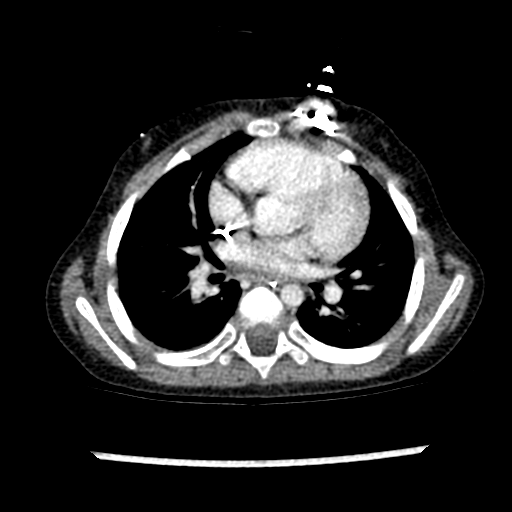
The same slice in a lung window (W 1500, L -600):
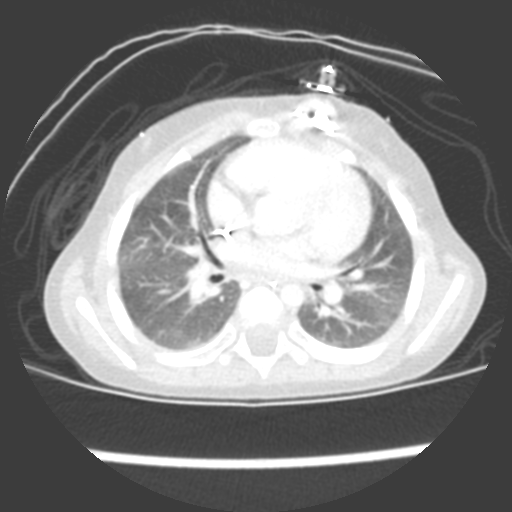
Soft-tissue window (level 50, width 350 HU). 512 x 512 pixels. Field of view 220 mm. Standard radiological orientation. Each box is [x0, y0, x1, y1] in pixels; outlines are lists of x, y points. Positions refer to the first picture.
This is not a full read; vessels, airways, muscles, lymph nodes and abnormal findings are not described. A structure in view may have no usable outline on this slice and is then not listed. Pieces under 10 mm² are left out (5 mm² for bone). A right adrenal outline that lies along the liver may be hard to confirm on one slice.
Axial CT, male, 2 years old, with intravenous contrast.
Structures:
Right lung: outline 237,134 245,136 247,142 225,157 209,181 206,208 211,227 205,229 201,225 191,197 188,204 190,223 200,233 201,239 192,244 186,243 180,249 197,258 185,274 187,282 184,288 192,306 217,296 230,282 237,284 239,295 233,311 215,334 182,348 166,347 146,336 124,305 119,278 120,243 134,209 160,179 208,148; area 25.9 cm². The heart is at outline 276,138 305,142 337,158 359,176 368,195 369,219 360,239 338,259 306,273 280,275 240,263 221,242 210,214 210,188 221,166 242,148; area 31.7 cm². Vertebral canal at [248, 326, 276, 351]. Esophagus: [265, 276, 282, 291]. Left lung: outline 371,183 376,184 388,198 409,237 411,273 405,295 395,308 396,315 383,323 385,330 365,343 343,345 335,339 330,341 323,335 307,331 298,313 302,307 310,306 319,319 334,318 339,321 348,334 352,332 348,324 358,328 370,325 352,317 342,301 354,292 364,292 377,298 376,290 387,286 364,281 363,278 368,269 386,266 390,260 388,257 377,263 370,263 362,256 356,261 350,258 364,242 372,222; area 12.4 cm². Bone at outline 79,297 82,297 87,301 95,315 97,322 109,339 132,360 135,365 133,368 127,366 122,361 92,323 79,311 76,306 76,301; outline 133,194 136,194 136,196 131,206 128,220 119,239 114,254 114,259 111,263 107,258 106,252 110,230 118,212; outline 109,285 112,286 125,311 132,327 132,333 135,341 130,340 123,334 113,318 108,303 107,295; outline 227,324 230,324 233,327 235,330 235,336 233,340 224,347 211,361 199,365 175,366 162,363 158,360 157,354 181,353 202,348 219,336 225,329; [166, 149, 189, 169]; outline 281,332 284,334 286,339 291,344 306,354 307,358 303,363 299,363 295,359 292,354 293,350 290,349 283,352 275,359 269,367 265,376 263,377 260,371 237,351 233,351 231,353 232,355 228,363 222,363 220,361 220,356 227,351 231,350 238,342 242,334 249,349 249,354 252,357 268,358 274,356 276,354 278,337; [240, 287, 281, 323]; [246, 118, 278, 139]; outline 294,322 296,322 306,334 327,346 341,349 363,348 380,344 383,344 384,346 378,355 373,359 365,362 335,363 325,361 312,355 290,335 290,326; [337, 150, 353, 162]; outline 389,183 391,183 398,192 405,198 413,211 417,230 414,234 407,227 394,203 389,191; outline 420,258 423,260 424,274 422,291 418,305 411,318 407,321 405,313 406,303 410,291 414,269; outline 458,275 462,276 463,280 457,294 445,309 422,344 416,350 411,352 409,350 410,346 434,318 447,292. Body surface (skin) at outline 318,90 327,90 372,112 395,132 425,169 448,221 475,257 483,277 483,293 473,320 454,348 430,370 405,381 358,391 303,397 226,399 160,395 111,385 90,374 52,329 46,310 46,287 56,262 85,222 122,153 156,124 201,104 236,98 293,96.